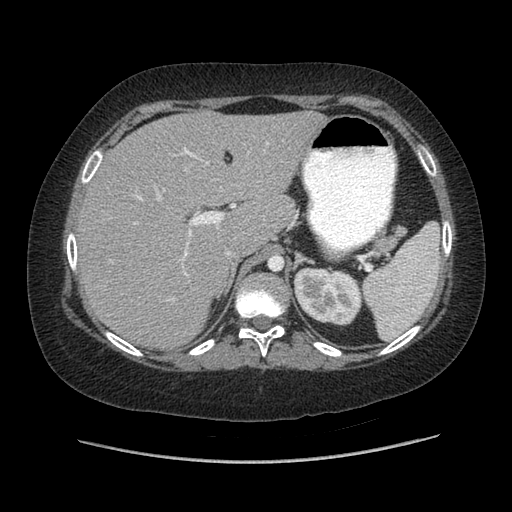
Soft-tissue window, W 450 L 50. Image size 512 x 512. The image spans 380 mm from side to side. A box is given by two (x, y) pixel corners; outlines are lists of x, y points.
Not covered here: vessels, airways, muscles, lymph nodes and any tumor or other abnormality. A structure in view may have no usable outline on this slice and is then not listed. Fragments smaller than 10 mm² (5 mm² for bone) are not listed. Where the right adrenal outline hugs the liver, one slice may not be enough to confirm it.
Pediatric CT, axial slice, 13 y, girl, IV and oral contrast given.
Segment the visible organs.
- Spinal canal: (253, 314)-(270, 330)
- Liver: outline (301, 110) (320, 112) (326, 118) (307, 140) (285, 190) (295, 203) (294, 215) (263, 245) (231, 261) (197, 333) (183, 345) (158, 349) (133, 343) (109, 328) (98, 317) (87, 297) (78, 259) (84, 197) (92, 178) (109, 154) (133, 132) (175, 115) (192, 112) (271, 115); 211.8 cm²
- Spleen: outline (433, 220) (440, 230) (439, 269) (435, 288) (417, 320) (394, 339) (385, 341) (378, 335) (374, 317) (362, 294) (362, 284) (368, 275) (386, 266) (406, 241); 30.9 cm²
- Stomach: outline (338, 116) (357, 116) (375, 125) (393, 148) (397, 171) (393, 207) (385, 227) (342, 259) (335, 260) (325, 256) (308, 225) (308, 194) (302, 185) (301, 163) (318, 131); 58.4 cm²
- Pancreas: outline (399, 224) (405, 225) (407, 227) (407, 231) (388, 253) (385, 255) (379, 255) (374, 248) (375, 243) (389, 230); 3.1 cm²
- Right adrenal gland: outline (242, 258) (243, 260) (240, 261) (237, 265) (231, 287) (225, 297) (224, 292) (229, 280) (232, 266) (236, 261); 1.1 cm²
- Left adrenal gland: outline (295, 250) (314, 259) (315, 263) (302, 261) (298, 265) (297, 269) (295, 271) (292, 271) (296, 258) (294, 252); 1.2 cm²
- Left kidney: outline (306, 268) (342, 272) (356, 282) (360, 295) (360, 305) (350, 321) (347, 323) (320, 321) (303, 309) (296, 297) (294, 283) (296, 274); 16.2 cm²
- Bones: (66, 234)-(76, 268); outline (97, 151) (101, 155) (100, 162) (90, 179) (84, 182) (82, 180) (82, 175) (88, 158) (93, 152); outline (108, 332) (130, 344) (141, 354) (134, 355) (121, 349) (108, 338) (106, 335); outline (210, 339) (213, 340) (213, 345) (209, 349) (197, 355) (193, 355) (190, 353) (191, 350); (236, 290)-(282, 317); outline (275, 326) (280, 326) (284, 332) (279, 337) (274, 337) (270, 341) (265, 355) (262, 355) (260, 346) (253, 338) (239, 336) (240, 330) (242, 328) (248, 328) (263, 334); outline (316, 342) (321, 342) (331, 346) (338, 350) (340, 354) (338, 356) (331, 356) (325, 354) (314, 345); outline (417, 326) (419, 327) (416, 333) (403, 345) (392, 351) (381, 353) (394, 340) (408, 330); outline (419, 148) (426, 150) (431, 156) (431, 159) (435, 166) (435, 173) (433, 175) (424, 167) (420, 159) (420, 155) (418, 153); (442, 222)-(451, 254)
- Skin surface: outline (192, 62) (331, 62) (370, 68) (406, 86) (437, 119) (457, 149) (473, 184) (483, 232) (485, 282) (479, 313) (467, 341) (435, 377) (401, 395) (347, 411) (275, 421) (220, 421) (109, 405) (77, 391) (51, 368) (32, 325) (26, 274) (30, 224) (42, 183) (73, 130) (109, 90) (144, 70)